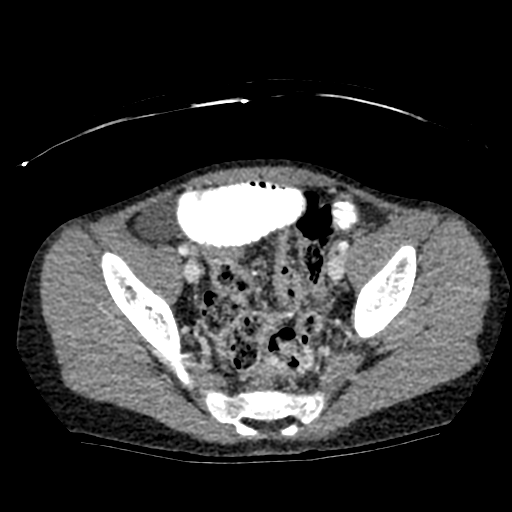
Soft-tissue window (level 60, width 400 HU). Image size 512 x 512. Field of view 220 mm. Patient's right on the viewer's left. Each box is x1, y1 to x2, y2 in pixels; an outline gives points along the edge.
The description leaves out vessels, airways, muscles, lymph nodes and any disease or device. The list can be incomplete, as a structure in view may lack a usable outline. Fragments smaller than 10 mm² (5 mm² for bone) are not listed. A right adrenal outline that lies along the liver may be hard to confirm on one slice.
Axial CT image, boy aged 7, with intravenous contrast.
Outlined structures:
The small bowel is at outline [240, 178, 259, 178, 297, 186, 305, 207, 289, 224, 246, 245, 199, 243, 180, 229, 176, 200, 181, 191]; x1=332 y1=192 x2=359 y2=233. Large bowel at outline [308, 187, 319, 190, 330, 201, 334, 235, 325, 258, 333, 294, 323, 330, 312, 341, 316, 360, 299, 376, 278, 378, 261, 374, 242, 380, 226, 365, 202, 329, 200, 300, 208, 286, 208, 276, 200, 247, 242, 248, 250, 276, 249, 303, 257, 310, 272, 311, 277, 305, 272, 275, 273, 253, 278, 235, 284, 228, 289, 235, 287, 261, 297, 274, 307, 274, 294, 223, 307, 208, 303, 191]. The rectum is at x1=252 y1=376 x2=272 y2=388. Bone: outline [107, 252, 118, 256, 147, 288, 168, 305, 179, 336, 177, 362, 188, 375, 189, 383, 179, 378, 172, 362, 139, 332, 115, 303, 106, 285, 101, 266, 102, 257]; outline [267, 391, 294, 397, 317, 394, 322, 397, 322, 407, 317, 416, 308, 423, 303, 422, 300, 417, 294, 414, 270, 419, 242, 416, 238, 421, 256, 432, 253, 435, 242, 435, 236, 430, 233, 423, 219, 421, 206, 403, 209, 392, 220, 393, 232, 399, 240, 394]; x1=282 y1=425 x2=297 y2=435; outline [405, 245, 411, 246, 415, 251, 415, 275, 405, 305, 381, 330, 371, 336, 362, 337, 354, 326, 354, 311, 358, 295, 395, 253]. Body surface (skin) at outline [247, 159, 289, 159, 323, 166, 385, 192, 444, 206, 467, 219, 486, 237, 510, 275, 507, 298, 510, 303, 483, 371, 467, 398, 447, 421, 426, 431, 355, 448, 220, 458, 150, 449, 86, 435, 69, 427, 52, 409, 24, 362, 17, 336, 24, 283, 43, 242, 57, 228, 77, 216, 191, 170].